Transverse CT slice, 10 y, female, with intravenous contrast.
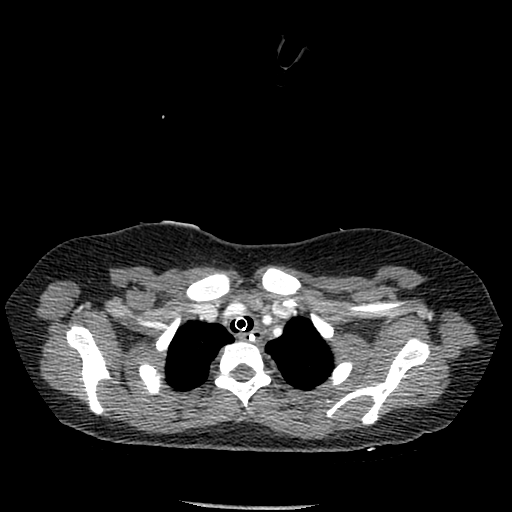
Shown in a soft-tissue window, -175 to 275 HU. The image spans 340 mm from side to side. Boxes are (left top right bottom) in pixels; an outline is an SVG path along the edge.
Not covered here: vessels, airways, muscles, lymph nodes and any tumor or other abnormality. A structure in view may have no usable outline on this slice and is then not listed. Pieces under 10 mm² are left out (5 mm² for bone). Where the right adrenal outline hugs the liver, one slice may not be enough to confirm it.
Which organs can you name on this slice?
Spinal canal, right lung, left lung and esophagus.
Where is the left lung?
Outline M298 317L305 318L311 323L331 354L332 367L329 374L323 381L309 389H301L287 382L275 360L266 350V345L284 332L287 323Z.
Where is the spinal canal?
At (233 365 253 381).
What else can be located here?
- Right lung: outline M189 321L220 324L229 333V341L218 350L209 364L206 379L196 387L180 391L166 379V359L170 343L178 329Z
- Esophagus: (241 330 263 342)
- Skeleton: outline M73 326L85 328L92 334L94 343L105 362L104 365L109 374L108 377L101 378L96 385V397L103 410L100 413H96L90 408L84 382L81 379L82 359L78 351L67 341V332Z; (139 363 159 393); outline M177 321H179V323L166 348L162 350L157 349L156 342Z; (187 274 227 301); outline M238 342L252 344L258 349L263 363L262 371L270 379L268 384L259 387L248 398L245 405L234 393L226 388L217 386L215 382L222 374L219 366L226 346Z with a hole M239 363L249 365L255 370L256 374L246 382H237L229 377V371Z; (262 268 300 294); outline M312 315L316 316L325 322L333 329V334L330 337H324L320 333L312 321Z; outline M412 339H416L427 345L429 351L428 356L425 361L410 367L405 372L406 375L401 378L397 386L389 393L381 404L377 413V418L372 423H364L362 420L375 403L373 397L369 394H362L347 400L328 416V410L348 394L383 383L386 380L396 356Z; (333 362 351 384)
- Outer skin contour: outline M161 221L191 224L240 244L289 243L352 228H376L410 236L448 253L478 276L499 319L495 344L471 393L449 422L406 443L325 453L128 445L96 439L63 422L40 393L16 344L8 318V300L35 264L59 244L81 236Z